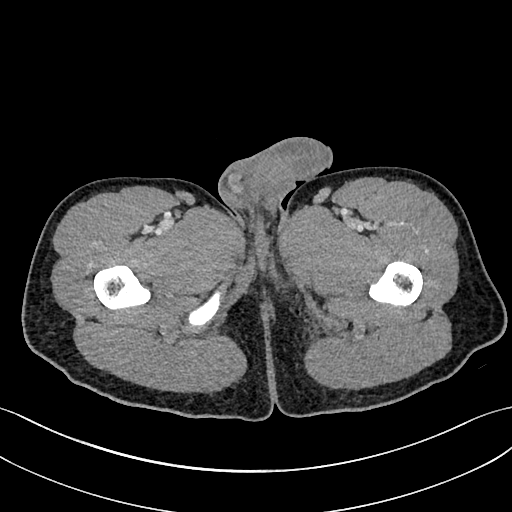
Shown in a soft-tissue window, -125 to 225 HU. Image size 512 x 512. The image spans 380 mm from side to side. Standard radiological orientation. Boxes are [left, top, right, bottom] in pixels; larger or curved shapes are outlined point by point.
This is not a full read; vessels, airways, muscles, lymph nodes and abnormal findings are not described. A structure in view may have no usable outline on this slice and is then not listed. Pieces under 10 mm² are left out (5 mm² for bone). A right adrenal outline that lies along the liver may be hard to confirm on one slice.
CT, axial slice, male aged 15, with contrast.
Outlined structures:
The gonads (testes) are at outline 221,182 225,183 234,193 245,199 247,201 247,204 241,209 236,209 227,203 219,191 219,184; outline 285,181 292,182 293,183 291,187 279,197 277,202 271,209 267,209 263,203 264,196 274,185; 4.7 cm². Right proximal femur at [94, 265, 149, 308]; 9.8 cm². Left proximal femur: [368, 262, 422, 305]; 9.4 cm². The other bones are at outline 216,293 219,295 219,298 217,309 214,314 202,324 191,323 189,320 190,314 203,306. Skin surface at outline 296,137 311,138 326,146 337,170 373,166 407,168 442,184 463,210 483,265 507,312 507,325 500,337 477,351 447,379 396,403 365,411 309,417 275,412 258,420 184,417 122,405 74,383 30,348 22,329 22,302 30,264 49,216 70,193 90,182 127,176 173,178 212,191 224,171 234,162.